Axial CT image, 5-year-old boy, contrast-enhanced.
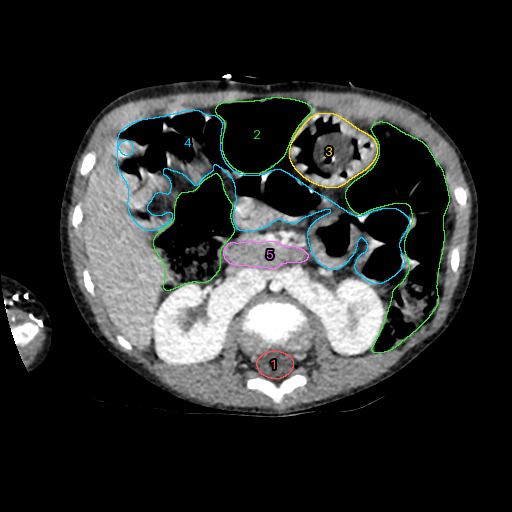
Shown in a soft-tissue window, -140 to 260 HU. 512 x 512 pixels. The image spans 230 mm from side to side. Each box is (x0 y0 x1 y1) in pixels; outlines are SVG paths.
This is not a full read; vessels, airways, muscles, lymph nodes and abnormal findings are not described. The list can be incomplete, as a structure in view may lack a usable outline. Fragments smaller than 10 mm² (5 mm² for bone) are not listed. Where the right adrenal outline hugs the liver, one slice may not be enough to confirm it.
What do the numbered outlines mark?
1: spinal canal
2: large intestine
3: stomach
4: small intestine
5: duodenum
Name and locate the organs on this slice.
| Label | Position |
|---|---|
| Liver | outline M111 141L115 143L116 171L126 189L127 213L143 232L147 246L160 261L163 271L150 338L144 350L136 347L110 316L94 276L86 243L88 184L98 160Z |
| Small intestine | outline M192 109L215 115L221 120L222 156L240 174L258 175L281 169L356 216L381 208H396L403 212L409 218V224L399 243L404 258L401 269L382 283H372L359 275L354 264L367 248L361 237L355 252L341 267L329 269L321 265L312 254L307 231L329 209L295 223L277 219L261 229H237L233 221L234 183L215 164L197 185L181 173L165 168L163 173L170 180V192L156 193L147 209L154 215L171 212L172 218L154 230L139 226L128 211V188L117 166L118 134L137 120Z with a hole M125 140L133 148L128 155L118 148Z |
| Gallbladder | (120 142 131 153) |
| Large intestine | outline M214 173L220 176L225 193L233 205L230 217L234 232L221 248L219 270L206 282L193 281L165 290L164 265L154 249L153 239L173 220L178 195L194 190Z; outline M271 97L305 102L311 106L312 111L298 126L284 156L277 163L260 173L238 171L224 157L221 142L225 124L216 114L215 108L222 102Z; outline M379 121L391 124L428 147L443 171L449 202L443 216L444 241L435 309L398 345L388 351L373 352L371 348L382 327L392 291L409 269L404 240L412 221L410 207L405 203H393L358 214L349 207L345 198L347 187L369 170L378 157L379 145L370 129Z |
| Right and left kidneys | outline M288 266L302 267L333 294L346 278H355L369 286L378 296L382 308L381 322L371 344L354 354L337 351L330 343L321 320L279 280L271 278L232 317L216 356L186 364L168 363L158 356L153 337L155 317L163 301L175 290L189 284L201 288V301L187 309L179 325L187 331L198 319L206 317L210 294L228 276L242 268L273 270Z |
| Duodenum | outline M246 241H275L284 246H296L303 249L308 254V257L304 261L287 262L275 268L235 265L229 263L223 255L225 246L230 242L239 243Z |
| Pancreas | (236 232 263 241) |
| Spinal canal | outline M274 350L289 355L293 360V367L291 371L280 378H271L261 374L256 365L257 359L262 354Z |
| Stomach | outline M318 113L340 116L370 135L376 143L377 154L373 162L338 187H325L309 181L294 168L289 158L290 144L295 135L311 116Z |
| Skeleton | (13 324 38 344); (72 205 82 227); (80 153 95 174); (83 270 93 294); (118 336 131 349); outline M266 302L288 303L298 309L305 318L302 324L297 326L298 329L288 333L289 336L283 342L266 341L258 333L243 329V324L248 312L258 304Z; outline M296 374L303 376L306 379V382L302 386L294 388L289 393H285L278 402L262 391L257 389H251L247 386L248 380L260 378L270 382L276 388H279L284 381Z; (450 248 459 271); (454 187 466 205) |
| Outer skin contour | outline M6 283L22 286L33 294L43 306L49 319V344L44 355L36 361L26 359L15 341L1 302L3 297L1 285Z; outline M222 78L255 85L291 82L346 84L403 99L428 114L452 140L465 161L475 189L477 235L473 266L461 303L447 326L421 352L386 379L303 413L237 415L196 405L164 391L128 367L100 342L82 317L64 271L60 245L62 199L75 154L94 119L113 101L140 88Z |